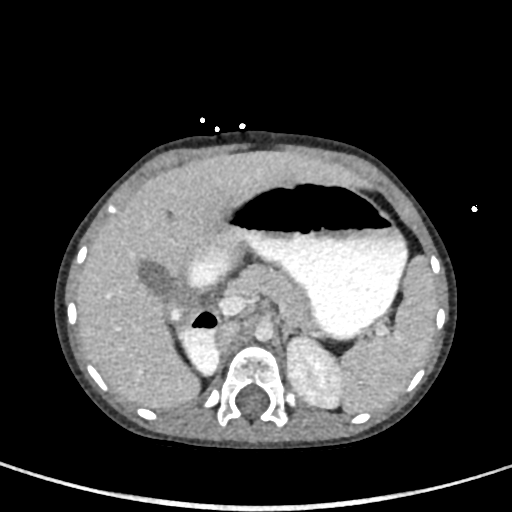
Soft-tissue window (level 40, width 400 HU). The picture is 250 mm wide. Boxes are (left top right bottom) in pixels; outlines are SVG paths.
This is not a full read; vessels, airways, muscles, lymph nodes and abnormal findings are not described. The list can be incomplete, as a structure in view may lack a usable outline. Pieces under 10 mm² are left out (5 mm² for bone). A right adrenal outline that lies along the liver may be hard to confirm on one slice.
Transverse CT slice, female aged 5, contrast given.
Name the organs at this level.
Spinal canal, liver, gallbladder, spleen, stomach, pancreas, duodenum and left kidney.
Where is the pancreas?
Outline M255 263L266 264L277 269L297 288L305 303L310 321V328L306 333L281 325L277 321L278 304L267 293L260 291L250 298H245L235 296L229 292L228 283L236 279L246 267Z.
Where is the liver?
Outline M253 152L286 153L334 163L365 179L374 188L327 181L269 185L238 201L201 233L186 252L177 277L153 258L137 259L133 263L135 278L159 303L170 342L199 385L197 395L177 407H151L137 403L122 395L104 378L84 346L79 319V284L84 265L112 218L146 182L194 162Z.
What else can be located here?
- Spinal canal: (235 385 269 417)
- Gallbladder: (135 259 177 299)
- Spleen: outline M420 255L427 260L434 288V316L427 353L413 376L389 401L369 411H346L342 407L344 378L341 356L365 340L385 335L393 328L404 296L407 268Z
- Stomach: outline M296 183L350 187L371 199L396 224L407 244L408 254L385 315L349 340L323 335L314 327L306 300L294 281L251 249L244 254L243 263L228 276L216 300L196 305L175 325H168L163 303L178 293L180 270L197 240L251 195L273 186Z
- Duodenum: (176 305 222 376)
- Left kidney: outline M296 336L314 340L339 363L342 390L337 406L324 408L312 405L304 401L292 388L287 376L286 352L290 340Z
- Skeleton: (68 305 75 322); (78 249 85 261); (88 367 105 387); (139 409 154 419); outline M247 348H260L271 354L277 365L279 379L284 390L283 395L285 396L288 392L294 395L293 405L287 401L283 402L286 420L281 425L262 418L270 405V398L258 383L251 380L235 396L234 403L239 412L238 416L230 418L224 424L218 419L221 403L218 401L212 405H207L210 395L214 391L219 392L222 389L233 359Z; (354 414 367 423); (410 372 422 388); (431 258 439 271); (436 311 443 325)
- Outer skin contour: outline M242 128L318 136L344 142L369 153L387 166L416 199L447 251L455 278L457 310L446 359L431 386L408 413L383 431L357 443L258 448L208 446L145 437L119 425L92 401L72 373L62 351L54 313L58 272L73 234L94 204L135 162L154 148L188 136L231 133Z